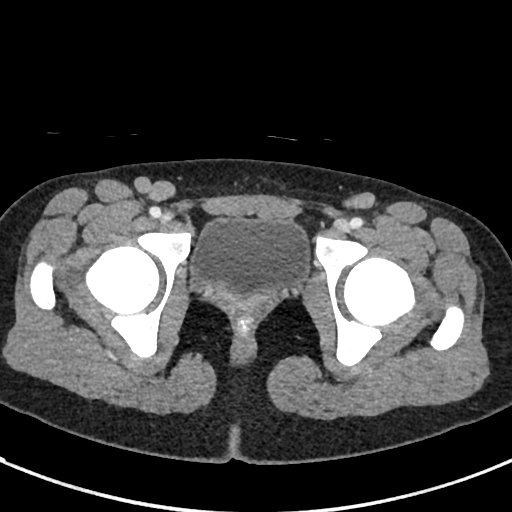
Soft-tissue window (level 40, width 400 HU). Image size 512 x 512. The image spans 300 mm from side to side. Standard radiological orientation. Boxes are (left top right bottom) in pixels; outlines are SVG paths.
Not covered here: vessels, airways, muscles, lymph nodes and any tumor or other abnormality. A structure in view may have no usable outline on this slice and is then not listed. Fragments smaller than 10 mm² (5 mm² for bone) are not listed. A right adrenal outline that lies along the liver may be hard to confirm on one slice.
Transverse CT slice, 12 y, girl, contrast given.
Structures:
The urinary bladder is at outline M216 217L284 220L298 224L307 237L309 248V268L305 278L295 287L257 297L241 296L198 281L190 269L192 252L203 227Z. Rectum at (234 312 253 340). Right femoral head: (30 261 55 310); outline M121 246H131L147 254L155 264L159 276L154 297L145 307L134 313H120L105 306L93 296L86 282L89 269L99 257L106 250Z. The left femoral head is at outline M371 258L385 259L402 268L409 277L414 293L411 308L395 320L382 325H373L357 319L348 309L344 297L345 282L350 271L359 263Z; (431 306 463 350). Other bones: outline M147 233H188L190 243L188 254L176 266L170 292L160 312L156 350L150 356L140 357L132 351L124 338L112 326L111 321L119 314L137 312L148 314L159 305L164 296L167 283L164 266L156 255L143 248L138 242V238Z; outline M318 237L356 242L367 250L364 256L342 268L335 284L336 304L341 315L348 321L372 325L381 334V337L364 356L352 365L343 364L336 356L337 324L331 304L326 271L316 255Z. Skin surface: outline M199 158L292 162L370 176L455 206L479 220L510 252L511 258L510 408L478 423L378 453L317 463L254 465L239 461L193 463L124 451L77 437L1 407V211L33 187L58 176L126 164Z.